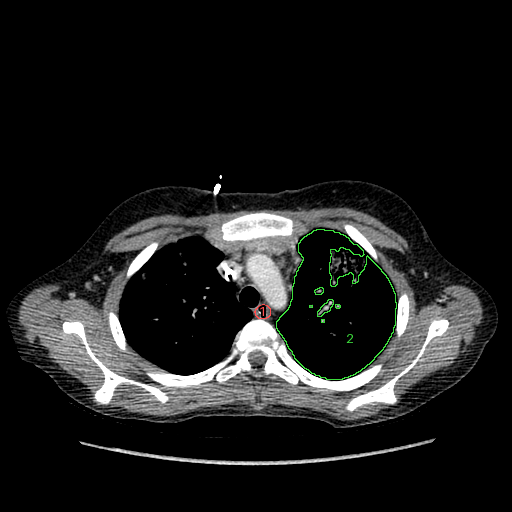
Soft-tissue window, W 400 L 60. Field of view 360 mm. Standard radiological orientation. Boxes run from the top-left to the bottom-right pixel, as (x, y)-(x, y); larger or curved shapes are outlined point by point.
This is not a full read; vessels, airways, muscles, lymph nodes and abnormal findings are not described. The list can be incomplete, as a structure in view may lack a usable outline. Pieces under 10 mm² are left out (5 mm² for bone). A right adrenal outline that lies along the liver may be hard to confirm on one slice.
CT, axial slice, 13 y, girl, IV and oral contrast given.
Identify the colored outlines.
1: esophagus
2: left lung
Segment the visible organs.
- Right lung: outline (189, 237) (201, 238) (218, 250) (223, 256) (215, 268) (217, 273) (238, 294) (248, 286) (253, 288) (258, 300) (250, 309) (251, 318) (237, 331) (227, 353) (219, 361) (201, 371) (182, 375) (150, 361) (130, 345) (120, 322) (120, 302) (128, 282) (156, 252); 63.1 cm²
- Spinal canal: outline (255, 350) (262, 351) (266, 356) (266, 359) (262, 365) (254, 366) (249, 361) (250, 353)
- Esophagus: (254, 304)-(270, 318)
- Left lung: outline (316, 229) (339, 232) (363, 250) (362, 256) (342, 247) (338, 251) (330, 250) (332, 286) (339, 276) (349, 272) (353, 274) (352, 282) (356, 282) (367, 255) (386, 275) (395, 293) (395, 325) (387, 343) (364, 368) (342, 379) (326, 379) (304, 368) (276, 328) (276, 321) (290, 304) (294, 276) (303, 259) (298, 252) (298, 243) with a hole (329, 299) (333, 301) (330, 309) (318, 316) (317, 312); 58.4 cm²
- Bones: outline (66, 321) (78, 321) (82, 324) (84, 327) (86, 342) (89, 348) (95, 357) (110, 371) (119, 376) (134, 380) (141, 384) (155, 387) (163, 392) (167, 399) (162, 402) (151, 392) (140, 385) (135, 383) (120, 382) (114, 388) (108, 402) (102, 403) (98, 401) (95, 397) (95, 394) (104, 383) (104, 374) (101, 368) (90, 357) (82, 339) (77, 334) (67, 334) (64, 332) (62, 325); outline (111, 313) (118, 319) (124, 337) (123, 349) (121, 349) (117, 345) (113, 338) (109, 324) (109, 316); outline (152, 244) (156, 244) (156, 248) (153, 253) (145, 262) (129, 275) (127, 272) (131, 263) (142, 251); outline (221, 363) (224, 363) (224, 365) (213, 375) (211, 379) (208, 381) (203, 381) (197, 385) (166, 386) (156, 381) (150, 375) (162, 373) (178, 376) (191, 376) (203, 372); outline (253, 320) (262, 320) (274, 329) (277, 335) (269, 349) (283, 366) (285, 363) (277, 353) (282, 345) (287, 354) (301, 368) (313, 376) (329, 382) (352, 378) (374, 366) (379, 366) (379, 371) (369, 381) (350, 390) (318, 388) (299, 378) (294, 384) (273, 372) (267, 372) (264, 369) (268, 359) (267, 354) (256, 347) (247, 354) (247, 360) (250, 364) (248, 370) (241, 368) (233, 376) (219, 382) (216, 376) (226, 368) (234, 366) (240, 359) (242, 353) (235, 343) (244, 327); outline (254, 213) (273, 214) (291, 220) (291, 232) (288, 235) (268, 235) (245, 240) (225, 240) (222, 237) (222, 226) (225, 223) (238, 217); outline (346, 226) (351, 226) (355, 228) (370, 243) (375, 250) (375, 256) (373, 256) (347, 233) (345, 227); outline (440, 319) (447, 320) (447, 329) (441, 335) (433, 337) (426, 344) (422, 354) (412, 367) (397, 379) (393, 388) (393, 394) (396, 399) (395, 401) (391, 403) (383, 401) (373, 401) (357, 406) (352, 410) (348, 409) (347, 406) (354, 398) (379, 389) (390, 380) (399, 375) (411, 364) (424, 345) (430, 324) (434, 320); outline (404, 295) (408, 299) (408, 321) (404, 331) (399, 334) (397, 330) (398, 302) (400, 298)
- Skin surface: outline (334, 180) (368, 182) (398, 195) (416, 214) (439, 252) (477, 282) (495, 306) (497, 321) (494, 332) (472, 368) (454, 385) (417, 409) (394, 419) (358, 427) (334, 427) (303, 417) (263, 415) (217, 415) (175, 423) (118, 419) (73, 400) (21, 354) (8, 317) (13, 298) (33, 280) (69, 258) (126, 199) (164, 186) (202, 188) (214, 194) (265, 193)